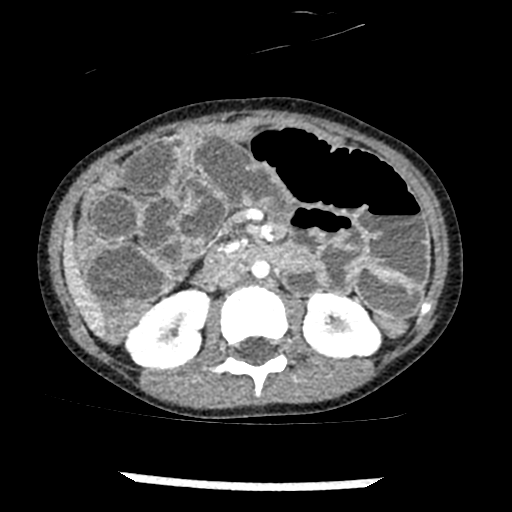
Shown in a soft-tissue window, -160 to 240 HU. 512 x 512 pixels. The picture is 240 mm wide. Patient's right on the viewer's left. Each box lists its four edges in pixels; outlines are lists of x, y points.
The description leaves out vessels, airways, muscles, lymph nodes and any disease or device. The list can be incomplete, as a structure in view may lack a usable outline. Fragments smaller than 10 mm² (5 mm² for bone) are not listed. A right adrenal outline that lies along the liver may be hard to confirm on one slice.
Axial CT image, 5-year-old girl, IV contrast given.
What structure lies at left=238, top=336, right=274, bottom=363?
Spinal canal.
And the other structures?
- Liver: outline (70, 220) (73, 232) (73, 255) (77, 270) (104, 319) (104, 328) (101, 335) (97, 335) (93, 332) (86, 323) (72, 297) (66, 281) (63, 248) (65, 231); 3.7 cm²
- Duodenum: outline (285, 243) (291, 246) (292, 259) (284, 267) (278, 266) (266, 259) (258, 258) (244, 270) (233, 269) (222, 273) (213, 290) (197, 287) (190, 282) (193, 275) (202, 266) (207, 254) (232, 253) (254, 246) (269, 246); 4.7 cm²
- Small intestine: outline (282, 125) (303, 128) (335, 145) (373, 152) (390, 163) (410, 186) (425, 214) (430, 241) (429, 272) (420, 304) (412, 315) (398, 318) (378, 313) (357, 295) (353, 287) (347, 293) (322, 290) (304, 296) (289, 291) (282, 280) (283, 271) (294, 259) (289, 232) (275, 225) (264, 211) (250, 206) (230, 209) (207, 240) (203, 252) (186, 263) (186, 276) (157, 297) (113, 306) (102, 305) (95, 299) (83, 273) (105, 242) (96, 232) (90, 212) (101, 195) (123, 189) (121, 172) (127, 158) (144, 146) (171, 135) (215, 133) (247, 148) (257, 130); 94.8 cm²
- Large intestine: outline (113, 164) (117, 164) (120, 167) (119, 186) (100, 193) (93, 200) (88, 211) (88, 219) (91, 227) (102, 240) (102, 244) (90, 256) (81, 270) (76, 261) (75, 253) (75, 236) (76, 228) (81, 216) (81, 203) (89, 187) (109, 166); outline (137, 304) (148, 304) (149, 306) (129, 329) (125, 337) (119, 343) (108, 343) (104, 339) (106, 319) (104, 316) (103, 309) (106, 307) (115, 308); outline (254, 116) (299, 120) (341, 136) (344, 141) (342, 143) (335, 143) (305, 127) (294, 124) (262, 124) (255, 128) (251, 132) (249, 138) (244, 142) (237, 141) (214, 131) (203, 131) (189, 134) (181, 133) (176, 130) (183, 126) (209, 123) (228, 123); outline (374, 314) (379, 314) (390, 319) (404, 320) (407, 322) (407, 329) (398, 337) (391, 338) (385, 334) (379, 327) (373, 317); 11.3 cm²
- Right kidney: outline (188, 290) (200, 291) (208, 297) (205, 320) (199, 330) (201, 341) (196, 353) (184, 363) (173, 367) (152, 368) (135, 362) (125, 347) (129, 331) (156, 304) (169, 296); 10.2 cm²
- Left kidney: outline (318, 293) (341, 296) (364, 308) (380, 334) (378, 348) (369, 355) (355, 354) (348, 357) (333, 357) (313, 348) (304, 336) (303, 323) (308, 311) (308, 302); 8.5 cm²
- Bones: outline (279, 355) (282, 355) (286, 359) (285, 367) (279, 372) (269, 372) (266, 375) (259, 395) (256, 395) (255, 383) (253, 378) (249, 374) (234, 374) (227, 370) (220, 372) (213, 371) (216, 367) (222, 364) (229, 357) (238, 361) (243, 361) (253, 366) (260, 366); outline (250, 286) (265, 288) (280, 299) (285, 311) (287, 328) (282, 336) (277, 339) (263, 335) (249, 335) (231, 344) (221, 330) (222, 306) (227, 297) (236, 290); left=422, top=303, right=429, bottom=313
- Skin surface: outline (254, 97) (290, 97) (329, 106) (392, 136) (416, 152) (440, 180) (455, 213) (463, 262) (461, 289) (453, 314) (434, 343) (406, 369) (371, 393) (336, 409) (310, 415) (202, 421) (159, 409) (138, 399) (96, 373) (67, 347) (52, 324) (40, 289) (37, 266) (39, 233) (48, 203) (61, 181) (78, 162) (101, 145) (154, 116) (181, 106)